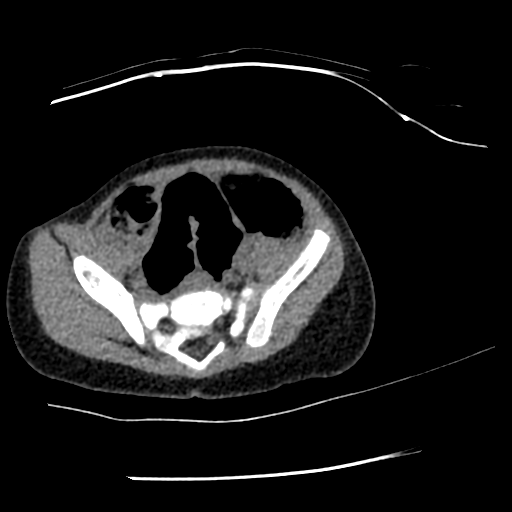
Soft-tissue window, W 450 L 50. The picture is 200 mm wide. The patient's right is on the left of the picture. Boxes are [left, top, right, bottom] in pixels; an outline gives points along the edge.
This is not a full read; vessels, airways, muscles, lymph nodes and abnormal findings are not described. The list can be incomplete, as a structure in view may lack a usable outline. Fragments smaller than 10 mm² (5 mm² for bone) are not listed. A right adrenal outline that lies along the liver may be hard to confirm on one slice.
CT, axial slice, boy under 2 years old.
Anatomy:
Small intestine at outline 149,181 159,182 160,184 155,216 148,236 142,243 136,244 115,235 108,227 106,215 112,201 122,189 131,184; [213, 170, 269, 181]. Large intestine: outline 188,171 198,171 227,184 281,180 303,201 307,223 293,238 251,238 226,281 168,298 157,298 147,291 142,280 140,255 154,230 164,185. The bones are at outline 81,255 97,264 131,294 143,329 144,342 142,344 138,343 128,333 112,312 96,301 82,287 73,268 74,259; outline 206,290 216,292 224,299 228,298 231,303 227,310 223,308 222,312 208,325 203,326 203,332 200,335 185,338 177,348 180,352 200,362 220,342 223,343 223,350 215,355 204,368 197,370 160,349 155,343 155,333 171,337 180,327 170,315 171,310 169,308 167,314 159,318 155,327 150,329 144,324 139,309 143,303 153,305 164,303 169,308 174,300 185,294; [230, 301, 246, 335]; [242, 288, 252, 299]; outline 316,229 321,230 329,237 324,252 310,272 281,303 266,342 260,346 251,346 246,340 260,308 260,302 264,293 300,256. Skin surface at outline 202,146 239,146 278,158 312,180 335,203 361,249 373,286 373,327 363,352 352,365 335,375 229,399 158,399 104,393 59,381 35,369 22,354 1,302 1,293 20,241 33,228 84,200 131,166 166,152.